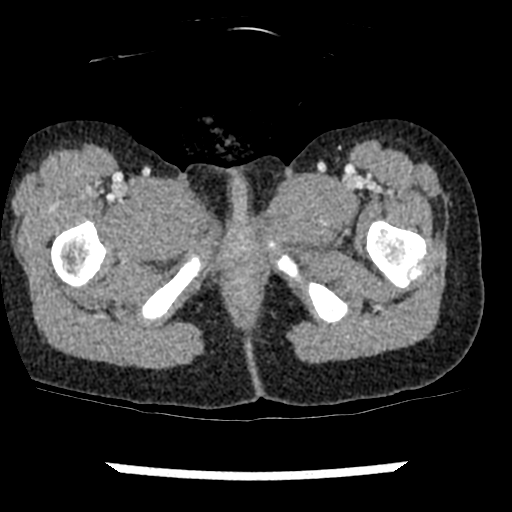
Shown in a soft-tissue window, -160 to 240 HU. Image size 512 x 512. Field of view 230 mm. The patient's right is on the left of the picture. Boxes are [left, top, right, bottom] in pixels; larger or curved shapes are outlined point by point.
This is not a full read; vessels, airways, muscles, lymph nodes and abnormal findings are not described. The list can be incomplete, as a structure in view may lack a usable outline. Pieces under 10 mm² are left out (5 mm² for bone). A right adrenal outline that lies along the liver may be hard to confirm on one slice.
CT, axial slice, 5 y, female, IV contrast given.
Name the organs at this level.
Right proximal femur and left proximal femur.
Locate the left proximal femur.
Outline 375,221 382,221 401,229 413,231 425,241 427,247 425,268 420,277 409,286 397,287 380,270 370,256 366,247 366,239 368,229; 5.9 cm².
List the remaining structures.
- Right proximal femur: outline 87,220 95,226 98,239 104,246 106,253 96,274 86,284 74,287 61,279 55,271 51,259 51,248 56,237 62,232; 5.3 cm²
- Other bones: outline 193,257 196,257 200,264 197,273 178,294 165,313 159,317 145,317 142,312 142,308 145,303 160,288 169,282; [278, 255, 297, 276]; [309, 283, 347, 322]
- Skin surface: outline 386,118 412,122 436,136 463,170 477,209 483,279 481,319 466,353 440,378 411,391 332,406 294,407 263,402 227,409 197,410 138,404 62,389 40,381 28,369 1,302 4,298 0,271 1,209 20,158 39,131 74,120 110,123 130,133 162,160 183,172 191,164 229,168 266,155 277,157 287,166 322,134 359,122